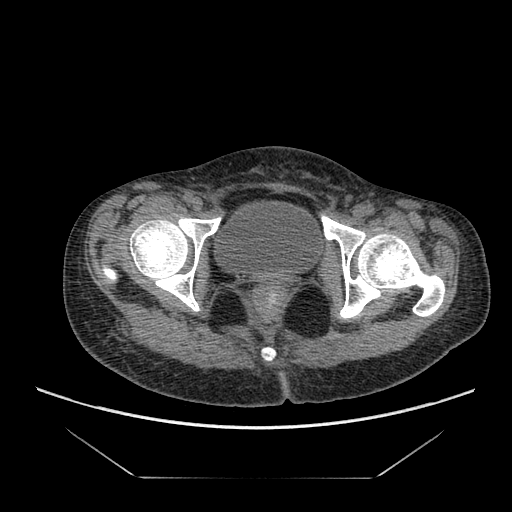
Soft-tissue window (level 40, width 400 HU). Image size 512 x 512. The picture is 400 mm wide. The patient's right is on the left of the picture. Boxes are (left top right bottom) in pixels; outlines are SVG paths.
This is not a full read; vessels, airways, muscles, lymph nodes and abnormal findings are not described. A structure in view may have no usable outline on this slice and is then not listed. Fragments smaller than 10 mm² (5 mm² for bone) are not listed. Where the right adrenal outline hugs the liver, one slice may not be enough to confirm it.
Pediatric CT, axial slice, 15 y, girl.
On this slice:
Bladder: outline M263 200L298 206L309 213L319 226L323 250L309 270L293 274L235 273L216 262L214 241L222 226L239 207Z; area 41.1 cm²
Rectum: outline M262 282H282L289 286L285 300L274 323L271 325H266L259 319L254 309L252 300L253 288L257 284Z; area 7.3 cm²
Head of the right femur: (103 266 117 280); outline M150 220L170 222L181 231L187 242L186 256L182 265L176 272L165 277H149L142 273L136 266L130 250L129 241L132 233L141 224Z; area 17.2 cm²
Head of the left femur: outline M384 233L397 236L407 245L422 273L436 276L441 280L444 287L443 298L438 307L429 315L421 316L412 309L424 293L422 286L415 283L398 288H379L371 285L362 277L358 261L360 250L370 238Z; area 22.0 cm²
Remaining bones: outline M183 218H194L200 220L219 219L216 230L207 236L201 245L199 257L193 274L191 291L198 306L197 310L192 309L174 294L156 284V280L158 278H165L177 272L179 274H185L194 266V241L189 236L186 237L177 226L178 222Z; (262 348 274 359); outline M324 216L364 234V242L355 248L349 261V274L352 279H355L359 275L368 284L377 288L379 290V295L371 299L359 313L352 317H343L340 314L346 300L342 252L340 243L336 239H328L325 236L322 222Z
Body surface (skin): outline M265 146L313 152L373 184L438 202L464 216L479 237L489 274V308L477 332L419 375L389 389L326 403H282L270 407H221L167 397L135 385L95 359L82 346L70 325L63 291L66 245L84 209L99 196L138 178L190 168L226 154Z